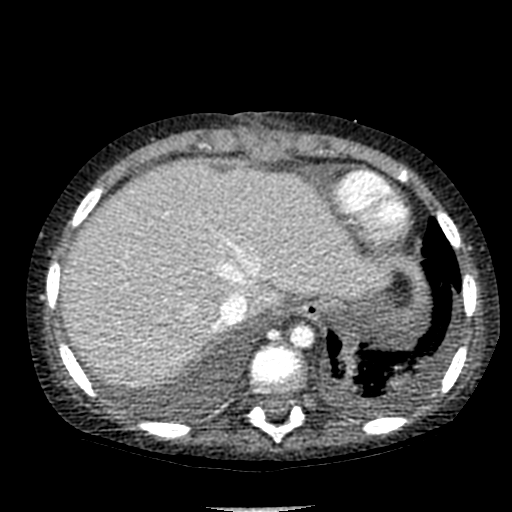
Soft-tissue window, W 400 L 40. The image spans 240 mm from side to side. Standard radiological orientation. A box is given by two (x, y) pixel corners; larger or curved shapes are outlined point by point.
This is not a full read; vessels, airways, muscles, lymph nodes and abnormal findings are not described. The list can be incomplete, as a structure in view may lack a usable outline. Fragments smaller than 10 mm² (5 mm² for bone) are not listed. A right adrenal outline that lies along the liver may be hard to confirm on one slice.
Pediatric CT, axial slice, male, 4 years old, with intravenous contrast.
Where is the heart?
Outline (342, 165) (372, 168) (390, 179) (405, 194) (413, 210) (413, 226) (399, 246) (383, 250) (366, 247) (349, 229) (334, 204) (329, 187) (332, 172).
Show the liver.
Outline (180, 164) (196, 164) (217, 171) (283, 172) (303, 178) (317, 191) (355, 247) (368, 259) (389, 269) (388, 282) (357, 299) (310, 291) (288, 294) (249, 319) (219, 332) (187, 367) (157, 385) (128, 390) (99, 380) (77, 355) (62, 314) (61, 282) (68, 253) (87, 222) (120, 190) (156, 170).
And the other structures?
Vertebral canal: (264, 395)-(289, 418)
Esophagus: (299, 301)-(322, 320)
Left lung: outline (428, 216) (436, 219) (461, 268) (461, 290) (454, 304) (449, 329) (434, 354) (421, 360) (410, 371) (394, 377) (380, 396) (364, 397) (353, 379) (360, 346) (367, 343) (386, 348) (406, 348) (422, 333) (428, 322) (430, 298) (420, 266) (418, 236) (418, 226)
Spleen: (366, 307)-(407, 326)
Bone: (47, 264)-(59, 306); outline (63, 345) (66, 346) (72, 353) (78, 365) (83, 371) (89, 382) (92, 395) (87, 393) (71, 376) (60, 353) (60, 349); (72, 189)-(100, 225); (142, 422)-(188, 437); outline (296, 406) (300, 409) (303, 415) (301, 422) (285, 432) (278, 441) (272, 435) (255, 425) (251, 421) (251, 418) (249, 416) (252, 410) (258, 407) (263, 412) (264, 421) (278, 428) (287, 424) (290, 421) (291, 412); (252, 347)-(296, 391); (364, 418)-(404, 433); (400, 173)-(405, 178); (438, 213)-(459, 246); outline (461, 348) (465, 350) (465, 359) (463, 365) (453, 384) (446, 391) (444, 391) (442, 389) (444, 376) (454, 356); (463, 276)-(476, 315)
Body surface (skin): outline (254, 111) (328, 114) (399, 138) (431, 159) (450, 179) (471, 210) (495, 273) (499, 327) (479, 379) (461, 407) (442, 425) (388, 446) (335, 457) (284, 462) (222, 461) (155, 453) (86, 433) (66, 421) (45, 395) (30, 352) (26, 286) (39, 232) (65, 187) (98, 151) (140, 126) (184, 114)